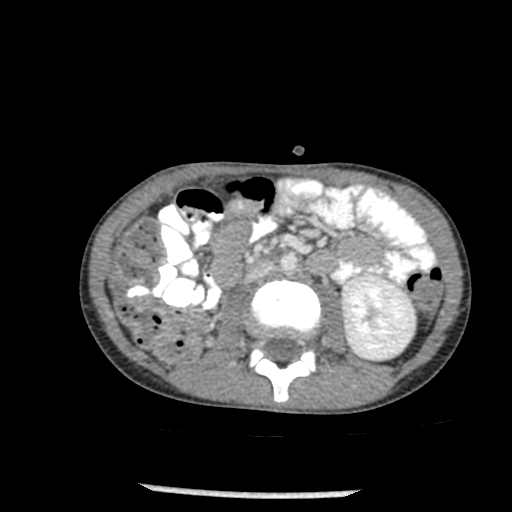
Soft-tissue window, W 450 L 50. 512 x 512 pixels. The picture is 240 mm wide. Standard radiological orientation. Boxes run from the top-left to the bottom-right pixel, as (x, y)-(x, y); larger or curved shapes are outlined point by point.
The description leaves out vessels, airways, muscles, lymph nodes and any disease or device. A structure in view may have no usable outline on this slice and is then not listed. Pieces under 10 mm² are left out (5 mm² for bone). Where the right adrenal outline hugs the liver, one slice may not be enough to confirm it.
CT, axial slice, female, 7 years old, IV and oral contrast given.
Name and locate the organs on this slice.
Small intestine: outline (258, 174) (308, 178) (335, 188) (357, 183) (377, 186) (398, 201) (425, 228) (436, 260) (423, 269) (410, 270) (400, 284) (371, 271) (354, 273) (341, 282) (310, 275) (304, 269) (304, 259) (316, 250) (339, 244) (346, 235) (329, 228) (316, 216) (298, 215) (287, 219) (245, 250) (241, 275) (228, 290) (219, 288) (221, 298) (213, 310) (173, 305) (153, 294) (127, 293) (137, 284) (151, 288) (157, 285) (159, 268) (167, 256) (159, 211) (173, 200) (182, 185) (215, 185) (224, 180); 49.4 cm². Large intestine: outline (142, 216) (158, 222) (158, 237) (165, 255) (156, 267) (155, 282) (149, 285) (143, 280) (136, 281) (127, 288) (125, 295) (127, 298) (152, 298) (167, 306) (208, 315) (209, 324) (202, 335) (201, 351) (191, 363) (164, 363) (143, 351) (113, 310) (107, 281) (110, 259) (124, 232); outline (434, 265) (437, 265) (442, 270) (445, 277) (445, 287) (436, 317) (430, 324) (420, 305) (404, 290) (404, 283) (410, 274) (415, 272) (425, 272); 20.0 cm². Left kidney at outline (363, 274) (378, 276) (391, 282) (407, 296) (415, 310) (415, 324) (409, 341) (397, 355) (387, 359) (364, 359) (352, 350) (346, 339) (342, 290) (350, 279); 11.2 cm². Bones at outline (255, 349) (259, 350) (263, 354) (262, 356) (264, 358) (274, 363) (279, 369) (285, 369) (290, 364) (298, 361) (302, 354) (311, 351) (314, 355) (315, 368) (306, 376) (295, 377) (287, 387) (288, 398) (285, 401) (278, 402) (274, 399) (274, 387) (271, 380) (267, 376) (258, 373) (255, 370) (255, 367) (250, 365) (251, 354); outline (283, 279) (305, 284) (317, 296) (320, 307) (319, 318) (316, 325) (308, 331) (300, 331) (284, 325) (278, 327) (266, 326) (260, 323) (253, 314) (251, 304) (258, 289) (268, 282). The skin surface is at outline (294, 160) (355, 163) (398, 174) (429, 192) (450, 216) (467, 256) (471, 299) (464, 331) (446, 363) (424, 385) (405, 397) (374, 409) (337, 415) (279, 413) (189, 403) (150, 391) (125, 376) (97, 344) (80, 302) (82, 258) (100, 218) (138, 183) (173, 166) (212, 161) (272, 165).